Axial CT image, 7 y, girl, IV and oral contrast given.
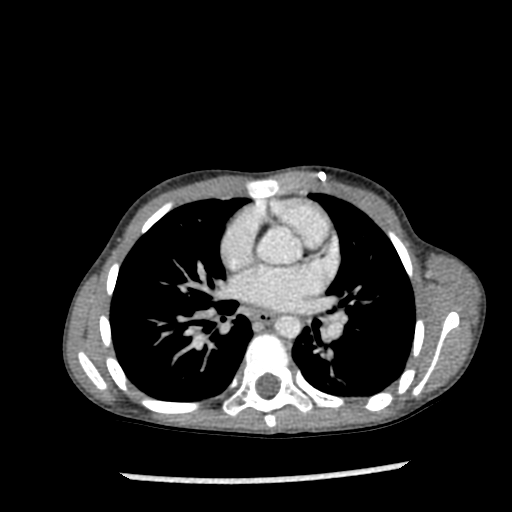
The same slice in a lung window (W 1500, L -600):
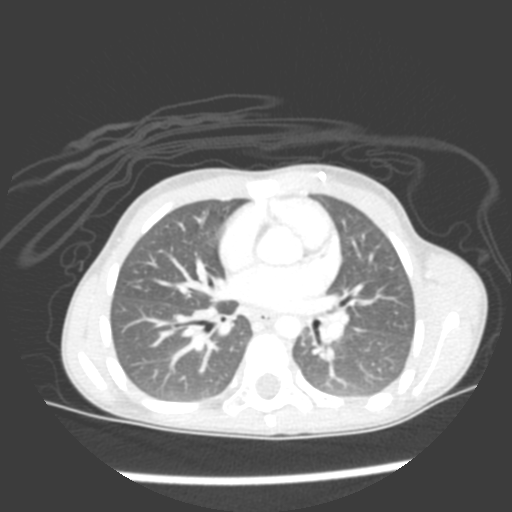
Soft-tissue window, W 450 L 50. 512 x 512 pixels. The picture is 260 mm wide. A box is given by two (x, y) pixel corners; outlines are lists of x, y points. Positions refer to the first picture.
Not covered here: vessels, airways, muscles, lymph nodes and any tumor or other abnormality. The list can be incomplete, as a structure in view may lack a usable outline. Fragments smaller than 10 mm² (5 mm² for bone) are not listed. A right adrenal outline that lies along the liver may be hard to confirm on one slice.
Anatomy:
Vertebral canal at outline (262, 376) (273, 376) (277, 379) (278, 391) (276, 394) (267, 397) (262, 395) (258, 391) (257, 383). Right lung: outline (233, 197) (243, 197) (248, 201) (230, 220) (221, 239) (220, 254) (226, 279) (219, 293) (237, 302) (237, 311) (251, 324) (252, 337) (235, 375) (221, 393) (198, 401) (153, 398) (130, 382) (112, 344) (109, 305) (120, 265) (135, 241) (175, 207) (199, 199). The left lung is at outline (298, 337) (301, 337) (302, 340) (308, 337) (311, 341) (311, 352) (315, 356) (317, 355) (327, 363) (328, 378) (322, 385) (318, 387) (313, 385) (305, 377) (292, 354) (294, 344); outline (319, 195) (350, 204) (384, 234) (403, 267) (413, 294) (413, 335) (403, 368) (394, 379) (371, 393) (350, 390) (349, 384) (336, 375) (335, 348) (350, 319) (347, 308) (356, 303) (365, 306) (380, 295) (360, 299) (357, 296) (363, 287) (361, 283) (339, 293) (330, 291) (342, 263) (342, 250) (338, 230) (318, 200); (331, 380)-(340, 387). Heart: outline (278, 197) (296, 197) (315, 203) (329, 218) (338, 239) (339, 264) (332, 280) (316, 300) (302, 310) (268, 311) (247, 303) (231, 287) (222, 261) (221, 243) (233, 215) (253, 201). Esophagus at (258, 312)-(276, 325). The bone is at outline (80, 352) (82, 352) (86, 356) (96, 369) (106, 385) (105, 388) (100, 389) (88, 376) (80, 363) (78, 357) (78, 354); (99, 316)-(110, 345); (106, 264)-(118, 294); (106, 358)-(126, 389); outline (168, 203) (171, 204) (169, 209) (143, 232) (142, 227) (145, 222) (160, 208); outline (144, 400) (192, 403) (195, 404) (196, 407) (195, 409) (189, 412) (162, 413) (154, 411) (144, 405) (142, 402); outline (265, 334) (282, 343) (287, 357) (286, 367) (296, 388) (303, 394) (308, 394) (296, 381) (296, 374) (299, 372) (313, 388) (339, 398) (342, 403) (337, 407) (321, 406) (311, 396) (309, 398) (311, 408) (305, 412) (294, 404) (287, 403) (268, 411) (248, 406) (235, 415) (227, 413) (224, 410) (224, 404) (242, 385) (248, 349) (255, 338) with a hole (266, 371) (278, 376) (281, 380) (280, 390) (270, 400) (261, 398) (254, 388) (256, 379); outline (264, 180) (274, 180) (277, 182) (278, 190) (272, 195) (264, 198) (258, 199) (253, 197) (250, 194) (248, 184) (251, 182); (265, 415)-(275, 426); (366, 393)-(391, 411); (390, 232)-(412, 275); (398, 370)-(414, 393); outline (452, 311) (454, 311) (458, 315) (459, 323) (456, 327) (452, 328) (446, 334) (443, 339) (433, 369) (430, 372) (420, 391) (415, 395) (413, 393) (413, 390) (424, 378) (432, 363) (440, 340) (443, 323) (448, 314); (413, 320)-(424, 355). Body surface (skin): outline (292, 166) (340, 168) (377, 183) (397, 201) (423, 239) (457, 257) (473, 271) (483, 289) (485, 316) (477, 347) (459, 379) (406, 419) (377, 429) (333, 435) (242, 437) (178, 431) (116, 415) (89, 400) (66, 368) (64, 327) (79, 284) (127, 210) (151, 188) (181, 174) (213, 169) (266, 171).